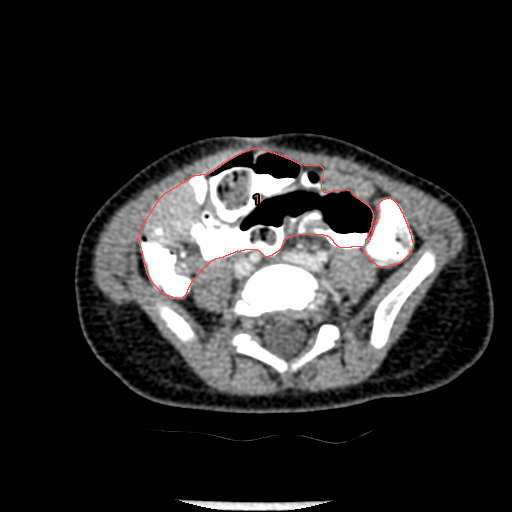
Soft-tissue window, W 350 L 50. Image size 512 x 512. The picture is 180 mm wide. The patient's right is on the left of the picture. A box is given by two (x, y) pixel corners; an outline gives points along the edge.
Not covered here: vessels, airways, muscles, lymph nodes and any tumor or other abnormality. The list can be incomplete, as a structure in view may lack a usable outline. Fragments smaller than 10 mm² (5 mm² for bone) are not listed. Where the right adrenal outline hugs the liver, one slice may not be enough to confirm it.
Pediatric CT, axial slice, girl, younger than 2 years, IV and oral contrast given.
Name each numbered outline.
1: large intestine
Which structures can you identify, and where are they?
| Organ or tissue | Where |
|---|---|
| Large intestine | outline (253, 148) (274, 152) (300, 164) (320, 165) (323, 168) (321, 189) (324, 192) (351, 190) (373, 212) (366, 243) (376, 222) (378, 203) (385, 198) (393, 199) (409, 228) (413, 242) (411, 251) (399, 263) (378, 266) (368, 258) (362, 246) (339, 247) (322, 234) (293, 235) (269, 256) (256, 249) (245, 249) (212, 260) (200, 270) (182, 298) (162, 293) (146, 273) (138, 243) (138, 234) (150, 211) (165, 192) (191, 176) (206, 174) (233, 156) |
| Skeleton | (162, 308)-(192, 339); outline (241, 333) (247, 334) (250, 337) (249, 338) (251, 341) (254, 341) (262, 349) (279, 361) (283, 362) (286, 365) (286, 368) (283, 371) (279, 371) (265, 361) (251, 355) (239, 352) (237, 350) (237, 345) (233, 341) (234, 338); outline (276, 264) (290, 265) (309, 273) (317, 282) (313, 299) (301, 309) (286, 308) (284, 310) (265, 311) (256, 316) (238, 313) (235, 307) (238, 301) (243, 298) (241, 294) (248, 280) (255, 273); (300, 325)-(338, 363); outline (425, 253) (428, 253) (433, 257) (434, 266) (432, 271) (405, 298) (393, 319) (386, 341) (381, 346) (376, 347) (371, 342) (371, 337) (374, 327) (375, 313) (380, 303) (409, 274) |
| Outer skin contour | outline (287, 133) (326, 135) (360, 146) (431, 181) (462, 205) (477, 232) (492, 292) (493, 322) (483, 352) (463, 373) (435, 389) (314, 412) (237, 414) (192, 410) (157, 403) (137, 394) (97, 358) (80, 325) (74, 271) (80, 240) (88, 223) (122, 184) (157, 158) (180, 146) (212, 137) (257, 138) |